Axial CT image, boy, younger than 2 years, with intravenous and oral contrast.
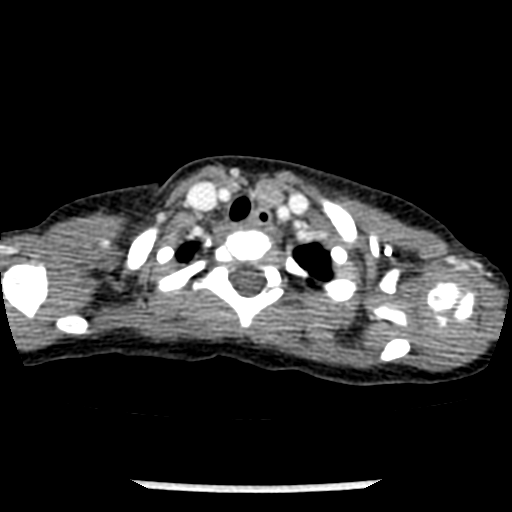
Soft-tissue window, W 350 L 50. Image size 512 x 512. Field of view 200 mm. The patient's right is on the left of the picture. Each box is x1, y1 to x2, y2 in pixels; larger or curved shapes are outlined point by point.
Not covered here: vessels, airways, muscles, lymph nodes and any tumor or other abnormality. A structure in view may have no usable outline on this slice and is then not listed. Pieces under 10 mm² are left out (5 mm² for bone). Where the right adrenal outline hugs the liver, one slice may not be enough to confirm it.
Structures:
Right lung: x1=176 y1=241 x2=198 y2=261
Spinal canal: x1=236 y1=268 x2=262 y2=293
Esophagus: x1=250 y1=208 x2=272 y2=225
Left lung: outline [309, 244, 317, 244, 327, 252, 330, 269, 330, 276, 327, 279, 321, 279, 312, 275, 297, 261, 295, 256, 296, 252, 300, 248]; 1.4 cm²
Bones: outline [22, 264, 33, 266, 41, 265, 45, 270, 47, 282, 46, 295, 31, 317, 12, 305, 6, 298, 3, 290, 4, 274, 13, 266]; x1=57 y1=316 x2=87 y2=333; outline [150, 229, 154, 229, 156, 231, 153, 245, 143, 263, 137, 268, 132, 269, 128, 265, 128, 254, 131, 245, 140, 235]; x1=157 y1=246 x2=173 y2=263; x1=159 y1=261 x2=204 y2=291; outline [219, 266, 225, 267, 227, 270, 227, 279, 231, 286, 240, 296, 245, 298, 252, 298, 264, 290, 268, 292, 273, 288, 268, 286, 268, 280, 263, 269, 266, 266, 272, 266, 279, 274, 280, 282, 277, 286, 282, 290, 282, 293, 275, 301, 256, 313, 247, 326, 243, 326, 237, 312, 225, 300, 206, 287, 195, 289, 193, 286, 195, 283, 200, 283]; outline [251, 230, 258, 231, 264, 234, 268, 238, 270, 243, 269, 248, 261, 257, 254, 260, 241, 260, 233, 255, 231, 259, 227, 261, 221, 261, 216, 258, 216, 250, 225, 244, 228, 236, 235, 232, 247, 232]; x1=286 y1=257 x2=305 y2=275; outline [325, 201, 338, 205, 351, 217, 356, 230, 356, 236, 352, 241, 346, 241, 332, 223, 324, 209, 323, 204]; x1=325 y1=279 x2=355 y2=301; x1=331 y1=246 x2=346 y2=264; x1=374 y1=306 x2=406 y2=325; x1=380 y1=270 x2=398 y2=293; x1=381 y1=339 x2=409 y2=360; x1=428 y1=283 x2=458 y2=311; x1=455 y1=293 x2=473 y2=320
Skin surface: outline [222, 155, 286, 160, 379, 188, 419, 206, 491, 261, 510, 280, 506, 303, 510, 303, 510, 307, 485, 363, 466, 377, 443, 383, 361, 386, 335, 383, 296, 372, 261, 369, 225, 359, 174, 361, 95, 356, 36, 362, 24, 356, 1, 309, 5, 305, 0, 282, 1, 233, 31, 225, 78, 198, 158, 180, 195, 160]